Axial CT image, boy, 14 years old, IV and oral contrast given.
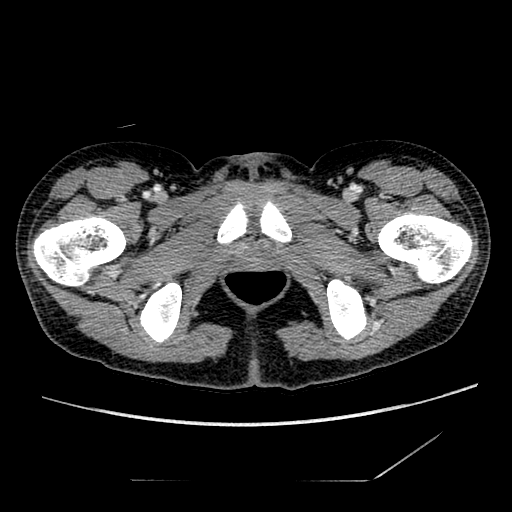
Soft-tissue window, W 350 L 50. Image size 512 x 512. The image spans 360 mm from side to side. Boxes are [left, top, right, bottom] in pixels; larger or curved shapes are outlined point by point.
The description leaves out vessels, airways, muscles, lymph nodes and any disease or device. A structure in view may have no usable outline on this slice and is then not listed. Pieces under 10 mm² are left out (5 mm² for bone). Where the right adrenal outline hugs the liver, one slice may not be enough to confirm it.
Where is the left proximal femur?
Outline 405,215 441,219 460,227 468,235 471,240 469,256 454,275 438,283 427,283 419,278 416,264 392,257 381,249 378,235 382,228 391,220.
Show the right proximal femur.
Outline 89,218 105,219 120,228 125,238 123,251 109,261 93,265 88,270 88,279 81,285 59,284 51,279 37,262 34,242 40,234 52,227.
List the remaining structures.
- Rectum: [219, 268, 290, 311]
- Prostate: [230, 239, 280, 267]
- Other bones: [140, 283, 181, 342]; [217, 204, 246, 243]; [260, 202, 291, 241]; [327, 279, 366, 339]
- Skin surface: outline 382,139 418,144 445,157 471,181 485,209 490,238 485,275 463,323 441,345 346,381 292,390 252,387 224,391 129,375 75,357 54,344 38,322 18,269 16,230 22,207 34,186 68,154 93,144 126,140 169,148 195,164 253,152 280,153 310,163 346,144